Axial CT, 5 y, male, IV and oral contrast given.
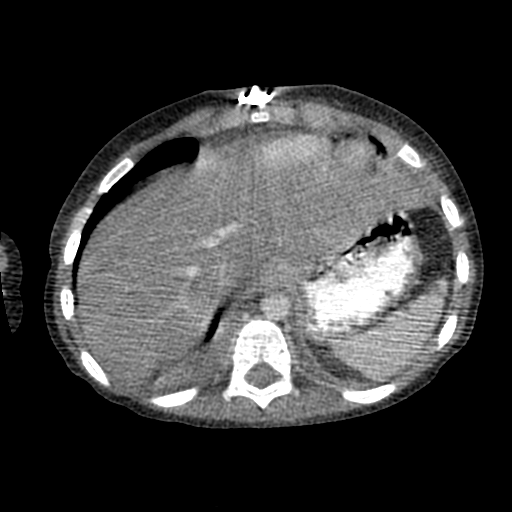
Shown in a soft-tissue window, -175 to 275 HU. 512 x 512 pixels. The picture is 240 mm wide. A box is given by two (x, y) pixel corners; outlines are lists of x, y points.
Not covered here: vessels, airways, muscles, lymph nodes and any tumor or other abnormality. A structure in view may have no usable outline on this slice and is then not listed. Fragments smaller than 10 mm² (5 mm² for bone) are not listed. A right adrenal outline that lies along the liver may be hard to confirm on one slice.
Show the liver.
Outline (241, 150) (248, 150) (277, 164) (329, 164) (349, 170) (369, 170) (389, 160) (423, 186) (424, 200) (392, 207) (378, 214) (298, 277) (263, 283) (249, 291) (226, 296) (215, 309) (201, 341) (170, 374) (160, 378) (141, 378) (118, 371) (90, 343) (80, 312) (78, 276) (93, 229) (117, 203) (154, 180) (203, 156).
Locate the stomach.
Outline (392, 210) (404, 210) (416, 224) (423, 240) (426, 266) (419, 285) (379, 318) (331, 339) (315, 339) (304, 322) (303, 281) (320, 263).
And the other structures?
- Spinal canal: (247, 362)-(275, 388)
- Right lung: outline (181, 138) (190, 138) (196, 142) (196, 151) (190, 158) (172, 163) (145, 175) (119, 192) (102, 207) (97, 207) (100, 200) (109, 193) (112, 187) (150, 152) (167, 142)
- Heart: outline (294, 133) (325, 136) (334, 144) (346, 138) (362, 137) (367, 139) (374, 147) (376, 159) (370, 166) (362, 168) (322, 160) (275, 162) (264, 155) (264, 145) (268, 140) (275, 136)
- Spleen: outline (435, 274) (448, 278) (443, 313) (427, 342) (401, 369) (379, 380) (334, 357) (330, 350) (332, 345) (364, 332) (388, 317) (417, 296)
- Bones: (60, 288)-(73, 319); (63, 229)-(80, 264); (81, 351)-(107, 384); (98, 158)-(133, 192); outline (193, 388) (196, 392) (192, 398) (177, 406) (165, 407) (158, 405) (152, 401) (154, 398) (158, 398) (176, 392) (190, 390); outline (252, 320) (268, 320) (279, 328) (290, 355) (291, 389) (288, 393) (271, 399) (265, 407) (261, 407) (246, 396) (231, 395) (227, 399) (224, 396) (230, 385) (234, 369) (232, 356) (235, 352) (236, 340) (239, 337) (238, 333) with a hole (259, 361) (269, 363) (283, 376) (282, 379) (263, 389) (248, 384) (243, 378) (244, 375); outline (388, 384) (393, 384) (395, 387) (394, 389) (384, 397) (369, 403) (350, 401) (346, 399) (343, 395) (343, 393) (346, 390) (363, 391); (397, 144)-(422, 167); (437, 315)-(456, 348); (441, 196)-(461, 227); (456, 252)-(469, 282)
- Skin surface: (1, 237)-(21, 310); outline (304, 84) (348, 88) (391, 106) (425, 130) (450, 161) (473, 209) (483, 259) (481, 295) (468, 338) (438, 373) (410, 396) (378, 411) (332, 422) (271, 428) (207, 428) (146, 417) (102, 396) (66, 364) (50, 336) (43, 312) (52, 229) (79, 176) (115, 135) (166, 105) (211, 90)